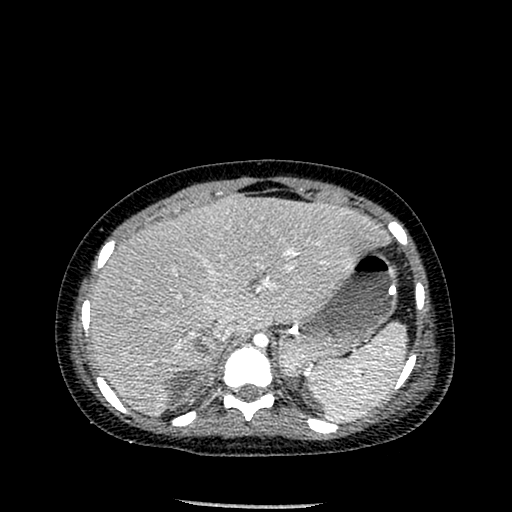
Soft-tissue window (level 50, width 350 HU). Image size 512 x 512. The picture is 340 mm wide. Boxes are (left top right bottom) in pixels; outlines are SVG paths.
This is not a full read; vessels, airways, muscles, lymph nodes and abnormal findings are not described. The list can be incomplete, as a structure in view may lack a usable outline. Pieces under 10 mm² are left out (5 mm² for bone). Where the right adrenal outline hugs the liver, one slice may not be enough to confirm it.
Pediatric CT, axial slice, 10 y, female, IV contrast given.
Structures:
[{"structure": "liver", "location": ["outline M236 197H271L341 206L380 225L390 235L391 242L364 251L324 299L305 316L290 323L276 322L257 332L232 336L210 363L175 371L169 381V401L164 411L157 416L142 413L116 391L94 350L91 310L98 279L118 247L142 228L217 200Z"]},
{"structure": "spinal canal", "location": ["(236 384 260 401)"]},
{"structure": "stomach", "location": ["outline M369 253L383 257L395 273L397 300L391 315L355 346L316 359L295 375H284L278 361L280 332L314 312L355 263Z"]},
{"structure": "spleen", "location": ["outline M393 320L405 326L407 336L403 362L393 385L384 398L364 415L346 423L327 420L322 404L308 389L309 372L320 360L347 357Z"]},
{"structure": "bones", "location": ["(81 301 90 330)", "outline M98 378H101L106 383L120 401L125 411H120L105 398L98 386Z", "outline M109 242H113V250L105 263L101 267H99L98 257L102 248Z", "(173 412 195 426)", "(224 347 271 387)", "outline M266 394H270L273 397L272 404L269 407L259 408L248 420L245 418V416L239 409L236 407H226L224 404V397L228 395L243 402L249 403L259 399Z", "(308 419 336 433)", "outline M391 222H395L398 224L404 231L406 235L405 243H401L390 231L388 225Z", "outline M411 356H415L414 365L402 384L399 387H396V383L403 367Z", "(416 284 424 308)"]},
{"structure": "skin surface", "location": ["outline M261 159L314 162L365 174L389 187L413 210L435 249L451 303L455 360L445 395L434 411L409 433L386 443L342 453L206 457L175 449L135 445L109 435L92 423L74 401L56 354V304L64 272L74 251L91 226L110 207L156 178L204 164Z"]}]